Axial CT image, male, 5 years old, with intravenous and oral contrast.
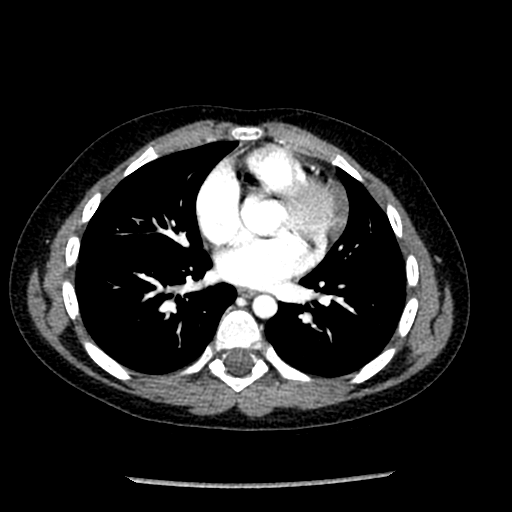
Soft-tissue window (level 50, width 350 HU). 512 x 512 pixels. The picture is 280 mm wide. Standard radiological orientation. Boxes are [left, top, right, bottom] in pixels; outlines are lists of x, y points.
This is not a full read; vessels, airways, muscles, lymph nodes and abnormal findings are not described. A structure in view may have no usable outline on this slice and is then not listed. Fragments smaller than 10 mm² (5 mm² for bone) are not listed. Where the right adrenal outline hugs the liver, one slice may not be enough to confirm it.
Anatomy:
| Label | Position |
|---|---|
| Right lung | outline 215,142 233,142 235,146 210,169 195,195 195,221 201,248 209,257 211,266 196,279 189,273 182,283 163,284 144,271 132,273 150,286 142,289 141,304 158,295 165,297 156,308 162,315 162,321 169,320 178,312 178,297 187,301 189,294 211,286 228,284 235,290 235,298 224,309 211,338 196,357 163,373 134,369 103,349 84,323 76,291 82,239 100,205 127,176 160,158 with a hole 163,212 176,221 177,230 187,232 188,248 161,234 147,236 136,233 154,228 149,221 152,215 163,226 with a hole 117,227 134,233 115,236 113,233 with a hole 180,319 183,321 182,346 178,349 174,332; 65.5 cm² |
| Heart | outline 253,144 281,146 310,160 327,174 334,194 327,245 321,257 302,275 267,286 236,283 219,271 202,241 196,213 199,190 216,165 231,153; 46.9 cm² |
| Spinal canal | outline 233,351 244,351 250,356 252,363 246,372 236,374 232,373 227,368 226,358 |
| Esophagus | [237, 287, 255, 298] |
| Left lung | outline 340,171 356,180 387,218 399,249 405,296 393,331 379,351 351,371 322,375 287,361 268,338 266,325 281,305 296,304 304,307 297,318 316,332 325,334 333,345 332,331 314,320 314,311 335,303 358,318 360,316 346,297 336,293 346,287 343,282 338,283 331,293 323,290 326,285 323,279 317,282 317,288 307,287 301,282 325,258 348,224 350,200; 40.7 cm² |
| Bones | outline 65,283 68,283 73,288 77,302 77,312 73,317 71,317 68,313 63,299 62,289; [65, 238, 79, 265]; [82, 194, 100, 221]; outline 87,344 95,346 112,359 128,376 125,379 119,378 100,366 89,354 86,347; outline 150,147 153,149 156,157 145,162 133,171 125,174 129,165 140,157; outline 208,347 211,351 210,357 197,371 188,371 200,360; outline 216,359 221,361 223,364 223,372 227,376 232,378 243,379 250,377 252,375 252,369 258,360 261,360 266,365 267,369 251,383 239,391 236,391 219,376 213,373 209,365; outline 234,311 246,312 251,316 257,326 258,338 246,347 234,346 228,348 218,348 217,342 219,340 217,336 219,328 224,318; [231, 128, 259, 139]; outline 270,347 282,362 289,367 302,373 307,377 307,379 300,380 285,377 267,357 266,354; [332, 156, 360, 179]; outline 387,350 392,350 393,352 389,360 382,368 360,382 354,381 354,379 367,364; [387, 206, 401, 235]; outline 412,299 414,299 417,302 417,308 410,328 403,335 400,331 401,317 406,305; [406, 256, 418, 284] |
| Skin surface | outline 184,105 248,109 289,107 318,112 369,132 412,164 455,234 469,283 469,318 462,343 446,369 428,387 399,405 336,425 283,431 199,429 151,422 124,413 73,387 33,353 16,325 9,298 14,250 31,213 63,171 98,137 138,116 |